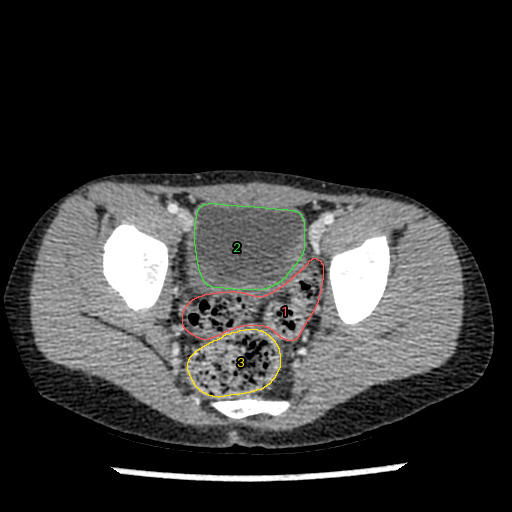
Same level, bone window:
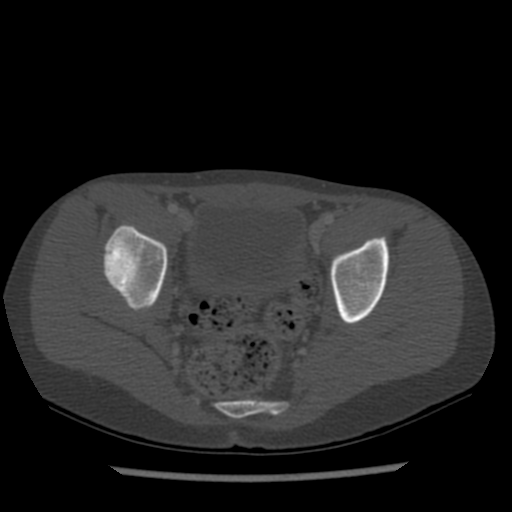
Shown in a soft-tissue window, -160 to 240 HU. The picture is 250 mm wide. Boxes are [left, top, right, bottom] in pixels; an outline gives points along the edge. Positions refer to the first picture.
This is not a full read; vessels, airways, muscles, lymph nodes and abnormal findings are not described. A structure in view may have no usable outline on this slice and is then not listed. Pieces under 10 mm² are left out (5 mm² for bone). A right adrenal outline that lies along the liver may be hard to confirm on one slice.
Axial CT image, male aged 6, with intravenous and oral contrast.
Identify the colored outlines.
1: large intestine
2: urinary bladder
3: rectum
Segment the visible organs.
[{"structure": "large intestine", "location": ["outline 312,258 323,264 322,285 315,309 296,339 284,339 262,325 243,325 208,339 196,337 183,327 182,313 192,299 204,294 230,291 266,295 288,281"]},
{"structure": "rectum", "location": ["outline 245,329 261,330 277,344 280,367 275,377 263,388 245,393 218,397 199,390 187,370 189,357 209,342"]},
{"structure": "urinary bladder", "location": ["outline 208,203 299,212 304,221 304,250 300,259 286,277 264,289 207,285 198,269 194,225 198,208"]},
{"structure": "bones", "location": ["outline 123,224 132,225 138,231 161,242 167,249 166,274 157,299 148,308 135,310 129,307 119,292 110,288 111,285 103,273 104,245 114,230", "[214, 399, 288, 418]", "outline 381,236 385,237 389,253 388,273 382,296 369,315 354,324 347,324 338,315 333,296 330,281 332,260 338,254 359,247 367,239"]},
{"structure": "skin surface", "location": ["outline 210,170 281,172 388,190 408,196 436,213 470,250 489,296 493,343 479,377 463,391 389,425 340,441 284,449 201,448 153,441 105,427 48,399 26,367 3,300 14,262 37,220 60,198 97,178 115,174"]}]